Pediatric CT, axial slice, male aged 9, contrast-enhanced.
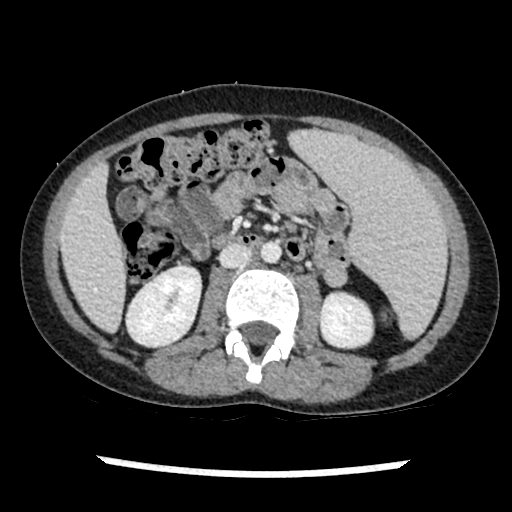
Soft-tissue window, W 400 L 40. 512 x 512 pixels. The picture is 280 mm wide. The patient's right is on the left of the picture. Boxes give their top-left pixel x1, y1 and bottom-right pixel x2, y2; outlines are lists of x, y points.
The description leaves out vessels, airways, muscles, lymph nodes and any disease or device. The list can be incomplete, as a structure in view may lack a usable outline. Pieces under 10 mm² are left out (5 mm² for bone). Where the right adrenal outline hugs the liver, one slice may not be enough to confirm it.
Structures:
Liver at outline [101, 162, 108, 166, 105, 201, 123, 260, 123, 300, 117, 328, 112, 333, 98, 326, 76, 299, 66, 274, 60, 240, 64, 216, 74, 193, 88, 173]; 21.7 cm². Small intestine: outline [262, 154, 298, 158, 347, 207, 346, 253, 351, 263, 349, 279, 344, 285, 328, 285, 313, 262, 317, 222, 311, 216, 285, 211, 269, 195, 245, 201, 228, 229, 213, 232, 208, 239, 211, 254, 202, 261, 190, 255, 179, 236, 169, 227, 144, 216, 121, 220, 115, 211, 117, 194, 131, 184, 148, 192, 167, 188, 174, 194, 178, 186, 197, 179, 213, 188, 232, 172, 254, 164]; x1=284 y1=237 x2=306 y2=261; 38.8 cm². Large intestine: outline [250, 117, 263, 118, 270, 126, 261, 151, 251, 164, 234, 169, 216, 181, 209, 183, 190, 177, 176, 185, 149, 189, 140, 178, 123, 181, 116, 173, 117, 157, 130, 152, 143, 138, 157, 134, 189, 136, 204, 127, 235, 127]; outline [139, 218, 148, 220, 154, 226, 174, 233, 179, 239, 181, 248, 175, 258, 145, 282, 136, 285, 126, 275, 119, 232, 124, 224]; 28.9 cm². Right kidney: outline [179, 265, 192, 266, 201, 279, 199, 300, 193, 320, 186, 332, 171, 343, 159, 347, 140, 345, 130, 337, 126, 329, 125, 317, 129, 304, 148, 281]; 13.7 cm². Duodenum at x1=210 y1=232 x2=265 y2=249; 1.8 cm². Spleen: outline [298, 129, 338, 132, 375, 144, 412, 168, 433, 195, 446, 231, 447, 266, 433, 314, 416, 337, 409, 338, 403, 334, 385, 292, 351, 258, 348, 244, 354, 219, 352, 209, 292, 147, 290, 136]; 48.2 cm². Left kidney: outline [338, 290, 362, 299, 371, 310, 373, 334, 369, 342, 361, 347, 351, 349, 335, 347, 329, 344, 322, 336, 320, 331, 322, 304, 330, 292]; 7.8 cm². Bones at outline [248, 270, 274, 271, 283, 276, 296, 294, 298, 308, 293, 328, 293, 344, 287, 357, 265, 363, 260, 369, 261, 379, 257, 383, 246, 378, 249, 366, 242, 358, 235, 356, 233, 350, 229, 354, 225, 343, 232, 329, 226, 310, 228, 294, 237, 278] with a hole [253, 319, 272, 323, 281, 332, 267, 351, 261, 365, 250, 361, 241, 335, 234, 329, 238, 324]. Skin surface at outline [225, 83, 309, 88, 375, 106, 421, 138, 466, 189, 485, 222, 493, 244, 499, 301, 495, 324, 483, 351, 448, 388, 402, 409, 349, 417, 303, 415, 250, 404, 166, 407, 138, 401, 99, 385, 70, 366, 42, 337, 24, 296, 20, 247, 28, 211, 46, 178, 82, 141, 129, 110, 177, 92].